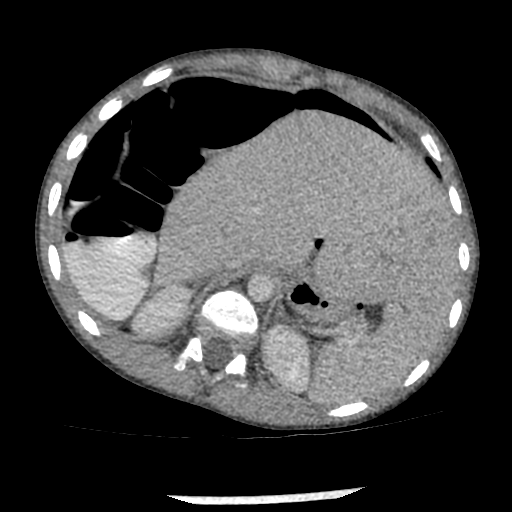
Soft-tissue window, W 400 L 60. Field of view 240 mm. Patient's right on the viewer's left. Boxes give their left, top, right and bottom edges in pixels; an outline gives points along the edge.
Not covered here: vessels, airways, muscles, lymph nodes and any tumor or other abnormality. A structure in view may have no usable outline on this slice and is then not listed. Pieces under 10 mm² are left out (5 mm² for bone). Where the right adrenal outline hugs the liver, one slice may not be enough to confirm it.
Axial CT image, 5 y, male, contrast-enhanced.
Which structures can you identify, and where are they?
Large intestine: outline (198, 75) (283, 88) (294, 95) (295, 106) (256, 136) (210, 158) (185, 181) (163, 213) (156, 252) (149, 267) (149, 284) (143, 298) (125, 320) (107, 323) (85, 306) (68, 274) (61, 238) (61, 207) (66, 185) (91, 138) (118, 110) (159, 84)
Right kidney: left=131, top=284, right=190, bottom=336
Liver: outline (301, 112) (329, 114) (378, 136) (433, 182) (451, 211) (457, 236) (453, 289) (433, 344) (415, 364) (412, 364) (414, 326) (401, 303) (347, 299) (320, 288) (314, 274) (314, 262) (326, 243) (321, 235) (313, 238) (309, 254) (293, 267) (286, 268) (256, 258) (233, 267) (154, 285) (162, 226) (170, 205) (183, 187) (218, 156) (247, 144) (282, 119)
Right adrenal gland: left=191, top=277, right=209, bottom=293
Spinal canal: left=202, top=334, right=232, bottom=366
Left kidney: outline (276, 324) (285, 324) (295, 329) (305, 338) (309, 347) (309, 377) (306, 388) (300, 393) (284, 388) (268, 367) (264, 347) (265, 335) (268, 329)
Left adrenal gland: left=273, top=301, right=292, bottom=323
Stomach: outline (293, 273) (299, 274) (310, 281) (327, 296) (346, 301) (351, 307) (348, 315) (334, 323) (323, 323) (300, 314) (291, 305) (287, 295) (290, 277)
Spleen: outline (387, 302) (404, 309) (413, 331) (411, 357) (399, 381) (387, 391) (372, 396) (335, 402) (311, 400) (308, 389) (315, 365) (316, 344) (326, 342) (357, 346) (379, 327)
Skeleton: left=48, top=183, right=61, bottom=214; left=48, top=245, right=60, bottom=279; left=66, top=134, right=86, bottom=159; left=78, top=311, right=99, bottom=335; left=98, top=99, right=121, bottom=120; left=143, top=68, right=171, bottom=85; left=175, top=338, right=202, bottom=369; left=202, top=291, right=257, bottom=333; left=225, top=354, right=245, bottom=374; left=330, top=401, right=367, bottom=416; left=404, top=360, right=428, bottom=385; left=421, top=134, right=440, bottom=160; left=449, top=186, right=461, bottom=213; left=449, top=300, right=461, bottom=327; left=458, top=243, right=469, bottom=269
Outer skin contour: outline (214, 48) (276, 51) (373, 82) (398, 95) (426, 116) (440, 132) (455, 159) (469, 197) (479, 247) (471, 307) (457, 341) (435, 373) (409, 398) (379, 417) (340, 428) (269, 430) (168, 397) (129, 381) (95, 358) (71, 333) (50, 299) (36, 256) (35, 222) (42, 182) (58, 146) (88, 110) (127, 79) (167, 58)